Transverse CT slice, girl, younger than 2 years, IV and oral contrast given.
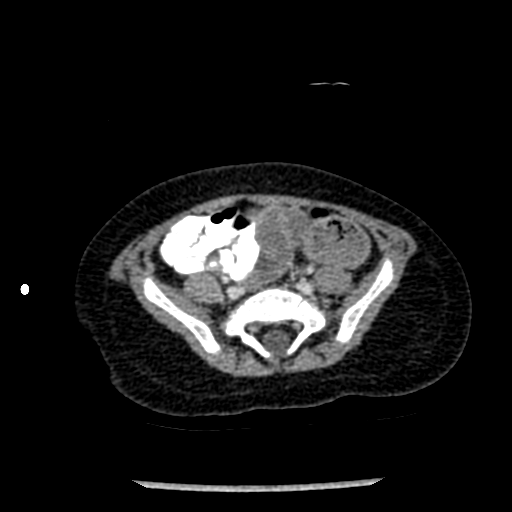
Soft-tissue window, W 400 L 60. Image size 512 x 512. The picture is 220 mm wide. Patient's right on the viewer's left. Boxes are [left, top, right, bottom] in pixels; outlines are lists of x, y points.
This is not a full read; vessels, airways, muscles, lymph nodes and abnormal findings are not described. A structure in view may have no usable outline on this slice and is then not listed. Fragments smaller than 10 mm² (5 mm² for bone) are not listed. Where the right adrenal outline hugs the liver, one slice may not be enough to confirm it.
Anatomy:
Small intestine: outline 273,204 316,205 328,208 338,216 321,219 309,226 299,248 293,252 289,270 264,287 249,291 234,283 225,273 216,271 179,273 160,255 160,243 167,229 189,214 207,215 223,205 254,208. Large intestine at outline 330,218 349,220 362,228 367,234 370,243 369,253 357,267 349,268 322,263 308,258 303,252 302,246 308,230 315,224. Skeleton: outline 147,278 149,278 178,309 199,320 207,326 214,340 219,346 219,349 216,352 212,353 206,351 200,341 188,327 176,317 146,297 144,293 144,281; outline 269,289 285,290 300,296 303,301 306,301 321,313 325,321 321,328 310,333 290,353 288,353 288,350 304,328 301,321 290,318 277,321 254,320 247,322 243,326 243,331 252,336 269,353 266,357 245,343 238,334 228,334 226,324 231,319 232,314 248,299; outline 386,260 388,260 391,263 391,280 367,305 358,319 349,339 344,342 338,340 336,338 340,330 344,314 349,308 360,300 369,291. The outer skin contour is at outline 266,161 312,166 367,186 413,212 443,240 463,270 471,300 467,340 458,359 443,376 422,389 398,396 356,396 308,408 190,418 146,409 116,388 84,330 75,304 75,278 86,247 121,207 164,180 213,166.